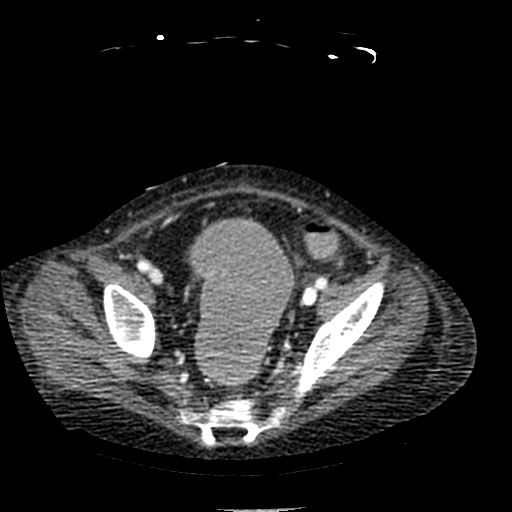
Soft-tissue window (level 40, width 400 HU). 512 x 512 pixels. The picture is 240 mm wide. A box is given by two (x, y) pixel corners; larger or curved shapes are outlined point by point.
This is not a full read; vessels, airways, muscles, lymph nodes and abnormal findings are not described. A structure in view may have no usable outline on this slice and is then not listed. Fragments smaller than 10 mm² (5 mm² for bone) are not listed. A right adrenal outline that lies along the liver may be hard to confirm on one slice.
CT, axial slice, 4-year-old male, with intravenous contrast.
On this slice:
| Structure | Location |
|---|---|
| Large bowel | outline (226, 218) (257, 221) (272, 233) (277, 245) (251, 251) (209, 275) (200, 277) (193, 270) (188, 258) (190, 246) (203, 229); (303, 222)-(340, 260) |
| Rectum | outline (268, 249) (280, 251) (289, 260) (293, 274) (291, 292) (253, 377) (239, 385) (224, 385) (205, 376) (195, 359) (194, 338) (200, 321) (202, 286) (207, 279) (239, 260) |
| Bone | outline (111, 284) (120, 286) (137, 298) (151, 314) (154, 326) (154, 339) (153, 347) (146, 357) (136, 356) (124, 350) (118, 345) (110, 332) (104, 307) (104, 293) (105, 289); (181, 412)-(198, 423); outline (238, 401) (249, 402) (249, 407) (247, 410) (247, 413) (250, 417) (249, 421) (260, 428) (266, 424) (272, 415) (272, 412) (276, 408) (283, 407) (285, 409) (285, 413) (280, 419) (279, 425) (277, 427) (262, 429) (251, 441) (246, 441) (244, 439) (248, 432) (245, 427) (239, 428) (234, 425) (229, 425) (226, 427) (212, 426) (210, 430) (213, 437) (213, 442) (210, 444) (205, 442) (202, 438) (202, 429) (199, 424) (209, 423) (211, 421) (210, 414) (214, 410) (231, 411) (233, 409) (231, 406) (232, 404); outline (374, 284) (381, 285) (382, 294) (377, 309) (366, 328) (351, 346) (308, 388) (298, 391) (304, 359) (318, 330) |
| Body surface (skin) | outline (222, 164) (269, 165) (297, 172) (323, 184) (380, 224) (439, 274) (462, 301) (475, 331) (475, 360) (464, 383) (432, 410) (364, 439) (310, 453) (247, 461) (191, 459) (143, 451) (100, 439) (62, 421) (41, 394) (20, 354) (1, 302) (1, 270) (82, 234) (158, 184) (194, 170) |